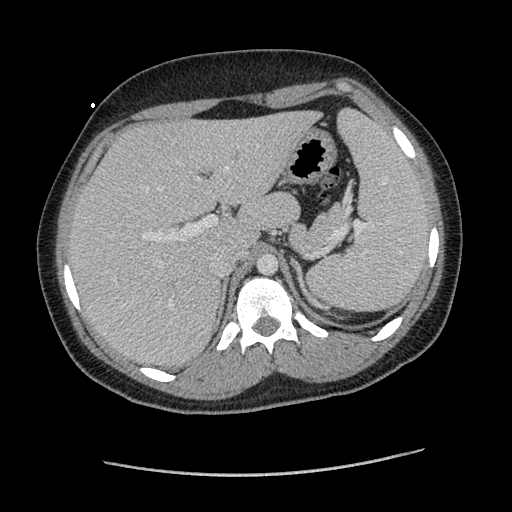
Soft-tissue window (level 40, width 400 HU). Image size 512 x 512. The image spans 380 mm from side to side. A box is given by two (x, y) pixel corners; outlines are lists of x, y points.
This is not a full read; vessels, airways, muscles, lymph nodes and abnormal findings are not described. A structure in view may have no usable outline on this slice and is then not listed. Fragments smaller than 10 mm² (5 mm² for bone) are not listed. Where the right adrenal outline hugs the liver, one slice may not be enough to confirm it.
Pediatric CT, axial slice, 16-year-old boy, IV contrast given.
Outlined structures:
Spinal canal: outline (265, 317) (270, 317) (279, 321) (279, 325) (277, 328) (269, 335) (260, 334) (252, 328) (259, 320)
Liver: outline (302, 110) (321, 112) (321, 115) (302, 136) (251, 211) (258, 235) (221, 282) (217, 316) (208, 342) (191, 359) (178, 365) (150, 365) (117, 349) (91, 323) (78, 293) (71, 261) (71, 233) (76, 212) (92, 175) (114, 140) (126, 128) (150, 121) (225, 121)
Spleen: outline (348, 107) (375, 123) (396, 144) (416, 178) (427, 217) (427, 240) (417, 278) (400, 300) (378, 309) (353, 309) (327, 301) (316, 296) (305, 279) (317, 264) (343, 255) (354, 244) (353, 223) (360, 218) (361, 177) (338, 127) (338, 114)
Stomach: outline (313, 129) (325, 130) (331, 136) (336, 149) (335, 159) (328, 172) (318, 181) (308, 185) (290, 183) (282, 177) (282, 170) (306, 134)
Pancreas: outline (335, 208) (337, 209) (337, 214) (339, 217) (339, 226) (335, 233) (326, 242) (319, 247) (310, 250) (296, 249) (290, 244) (288, 235) (290, 229) (294, 224) (303, 224) (307, 229) (321, 214)
Large intestine: outline (336, 163) (339, 165) (341, 169) (339, 181) (331, 195) (328, 198) (323, 199) (321, 194) (322, 184)
Bones: outline (65, 266) (68, 267) (72, 276) (76, 292) (78, 295) (79, 308) (77, 308) (73, 304) (68, 295) (64, 281); outline (145, 367) (158, 369) (174, 377) (169, 381) (159, 381) (153, 379) (141, 371) (141, 369); outline (260, 278) (277, 282) (289, 298) (291, 324) (297, 340) (282, 337) (277, 339) (270, 352) (260, 341) (242, 349) (240, 341) (242, 328) (240, 326) (229, 344) (224, 349) (218, 349) (217, 345) (226, 326) (231, 322) (240, 325) (237, 317) (237, 305) (242, 288) (249, 281) with a hole (262, 306) (271, 316) (281, 322) (277, 330) (267, 337) (256, 333) (251, 328) (259, 317); outline (297, 313) (323, 329) (327, 333) (327, 335) (322, 338) (315, 336) (311, 332) (302, 327) (295, 317); outline (396, 318) (401, 318) (400, 324) (390, 335) (380, 340) (372, 339) (386, 324); outline (394, 128) (397, 128) (411, 144) (414, 151) (414, 155) (412, 157) (406, 155) (400, 147) (394, 135); outline (434, 228) (438, 234) (438, 251) (433, 265) (430, 265) (428, 246) (431, 231)
Skin surface: outline (258, 48) (322, 52) (358, 64) (434, 139) (449, 166) (461, 215) (461, 259) (447, 319) (435, 340) (418, 357) (379, 381) (351, 393) (223, 415) (175, 413) (135, 403) (89, 378) (72, 360) (54, 327) (40, 285) (36, 255) (38, 228) (46, 199) (91, 113) (125, 80) (147, 68) (184, 56)